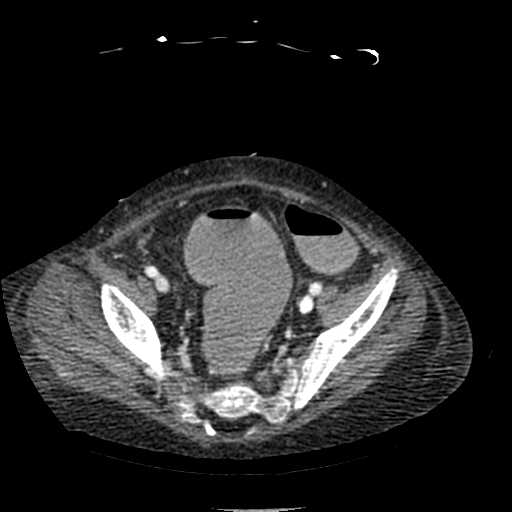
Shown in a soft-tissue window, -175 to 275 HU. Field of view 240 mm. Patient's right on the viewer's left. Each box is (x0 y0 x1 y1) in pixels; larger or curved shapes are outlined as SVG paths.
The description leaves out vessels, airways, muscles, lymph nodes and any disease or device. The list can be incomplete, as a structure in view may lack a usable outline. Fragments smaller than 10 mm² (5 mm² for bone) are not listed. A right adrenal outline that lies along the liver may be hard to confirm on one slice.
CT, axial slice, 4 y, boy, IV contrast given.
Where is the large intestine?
Outline M230 206L249 208L260 214L279 236L284 254L211 285H203L186 267L184 238L202 213Z; outline M288 202L335 218L358 245V255L355 261L344 271L333 275L319 273L307 266L300 257L286 227L283 208Z.
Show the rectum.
Outline M281 260L286 262L292 273V286L285 305L262 339L251 364L239 374L226 376L208 362L202 351L205 295L218 284Z.
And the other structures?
Bones: outline M106 284L117 288L145 314L153 325L160 345L159 357L162 375L157 373L150 374L147 371L150 366L126 347L110 328L102 307V288Z; outline M183 400H189L192 403L195 413L199 417L202 419L207 418L209 420V425L214 431L212 435L209 434L200 425L193 423L183 417L180 410V403Z; outline M392 269L396 271L394 284L378 318L334 366L315 393L301 407L291 411L287 420L290 425L272 422L261 411L254 410L234 420H227L206 405V398L232 386H245L259 396L273 397L281 392L290 371L294 375V384L293 392L287 399L293 403L305 384L301 381L304 362L314 350L317 338L353 313Z
Skin surface: outline M233 155L281 158L325 175L382 217L417 250L459 304L471 334L469 368L447 398L409 421L356 441L304 453L242 460L200 459L129 447L77 431L56 415L20 354L1 301V281L72 240L121 200L159 176L193 162Z